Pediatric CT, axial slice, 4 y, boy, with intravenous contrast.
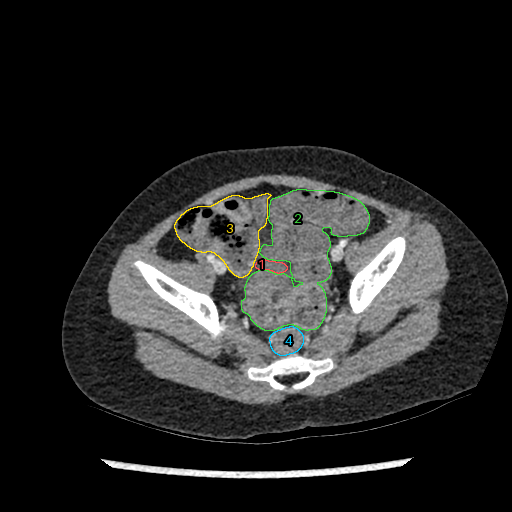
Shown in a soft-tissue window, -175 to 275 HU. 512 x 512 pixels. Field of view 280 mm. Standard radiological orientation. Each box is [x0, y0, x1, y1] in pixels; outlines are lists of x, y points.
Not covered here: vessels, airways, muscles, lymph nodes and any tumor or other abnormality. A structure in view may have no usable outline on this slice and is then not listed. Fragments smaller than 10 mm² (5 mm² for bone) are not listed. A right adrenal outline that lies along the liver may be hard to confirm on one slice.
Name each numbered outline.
1: urinary bladder
2: large intestine
3: small intestine
4: rectum
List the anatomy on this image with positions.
- Small intestine: outline 265,193 271,195 267,199 266,223 258,231 259,248 253,266 243,277 234,275 213,252 196,251 182,242 176,234 176,220 190,208 210,206 231,195 251,198
- Large intestine: outline 296,189 334,191 351,196 364,205 369,223 365,231 357,235 337,236 331,234 329,227 322,229 330,241 327,257 331,273 326,280 317,283 326,297 326,312 320,325 308,330 292,324 264,330 242,311 241,300 245,297 248,277 258,270 292,276 288,261 267,259 259,251 263,244 272,244 272,225 268,220 270,200
- Urinary bladder: [255, 258, 287, 273]
- Rectum: outline 289,326 297,328 302,333 303,343 297,351 286,355 279,355 272,350 270,346 269,337 273,332
- Bones: outline 139,260 154,267 187,289 207,295 216,307 219,324 224,328 214,336 194,319 158,295 135,265 135,262; outline 295,356 314,361 329,358 333,366 328,371 318,374 309,385 297,389 293,386 306,379 310,374 309,371 291,371 288,373 275,374 273,379 284,387 282,389 275,389 265,380 251,379 248,376 248,370 251,367 264,368 278,360; outline 397,237 402,237 405,241 404,253 399,265 370,303 362,311 355,313 349,301 349,291 353,279 389,242
- Skin surface: outline 282,145 323,146 363,158 437,199 483,244 501,274 508,298 495,343 476,382 447,399 372,421 229,440 183,435 129,421 90,400 76,385 66,365 62,324 74,283 113,221 146,186 181,162 220,150